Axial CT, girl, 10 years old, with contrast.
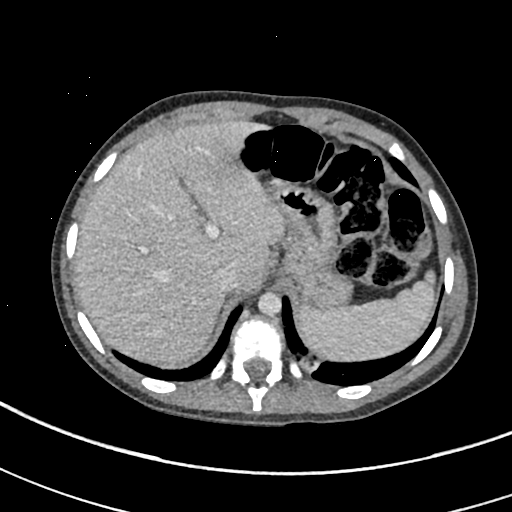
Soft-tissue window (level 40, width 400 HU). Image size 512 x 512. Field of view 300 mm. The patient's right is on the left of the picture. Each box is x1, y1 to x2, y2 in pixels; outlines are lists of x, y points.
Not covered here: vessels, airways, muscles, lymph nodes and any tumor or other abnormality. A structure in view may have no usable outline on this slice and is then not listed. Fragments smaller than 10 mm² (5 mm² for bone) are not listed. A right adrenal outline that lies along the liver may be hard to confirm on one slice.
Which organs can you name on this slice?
Liver, right lung, large intestine, spinal canal, stomach, left lung and spleen.
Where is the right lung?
Outline [237, 308, 239, 308, 240, 311, 231, 326, 229, 338, 223, 352, 211, 369, 200, 377, 194, 377, 192, 379, 161, 379, 159, 377, 153, 377, 131, 367, 118, 356, 121, 355, 130, 360, 134, 360, 139, 364, 145, 364, 160, 370, 183, 370, 185, 368, 189, 368, 203, 360, 214, 349, 226, 327, 226, 323, 230, 315].
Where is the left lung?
Outline [285, 299, 287, 300, 289, 308, 291, 310, 291, 320, 293, 323, 293, 327, 297, 337, 303, 346, 302, 350, 292, 350, 288, 344, 286, 333, 284, 330, 286, 326, 282, 318, 282, 305]; outline [428, 329, 430, 330, 428, 337, 419, 350, 403, 364, 381, 377, 364, 383, 341, 385, 338, 383, 321, 381, 313, 375, 320, 366, 326, 362, 334, 364, 353, 364, 355, 362, 382, 360, 389, 356, 399, 354, 415, 344]; x1=392 y1=160 x2=413 y2=181.
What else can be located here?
- Liver: outline [218, 121, 249, 121, 269, 126, 253, 129, 241, 138, 237, 161, 278, 207, 285, 231, 269, 252, 261, 286, 251, 291, 230, 291, 225, 296, 217, 323, 204, 349, 194, 358, 174, 367, 151, 365, 107, 344, 87, 316, 75, 277, 80, 226, 97, 189, 130, 148, 169, 130]
- Large intestine: outline [288, 122, 309, 126, 342, 145, 356, 144, 373, 150, 381, 157, 391, 183, 407, 186, 418, 193, 431, 230, 432, 243, 429, 255, 421, 262, 413, 280, 402, 286, 381, 288, 339, 274, 332, 265, 338, 242, 339, 214, 331, 201, 312, 187, 275, 183, 244, 166, 239, 152, 242, 140, 253, 131]
- Spinal canal: outline [253, 359, 262, 359, 266, 361, 269, 365, 268, 374, 260, 380, 252, 379, 246, 371, 247, 363]
- Stomach: outline [285, 187, 308, 190, 331, 208, 335, 222, 335, 244, 330, 266, 353, 288, 347, 302, 332, 307, 314, 305, 303, 296, 296, 282, 284, 269, 282, 259, 289, 244, 289, 226, 273, 192]
- Spleen: outline [428, 268, 433, 269, 436, 275, 432, 306, 418, 334, 404, 348, 374, 359, 329, 361, 316, 356, 305, 344, 298, 325, 301, 299, 319, 309, 392, 299, 400, 290, 411, 288, 421, 280]
- Bones: x1=66 y1=224 x2=77 y2=257; outline [79, 312, 81, 312, 89, 322, 98, 337, 103, 352, 101, 352, 94, 346, 82, 329, 78, 321]; x1=94 y1=153 x2=115 y2=180; outline [144, 378, 150, 378, 172, 383, 175, 388, 169, 392, 156, 392, 148, 389, 142, 383, 142, 380]; x1=212 y1=361 x2=224 y2=379; outline [252, 320, 268, 324, 279, 336, 280, 351, 278, 358, 281, 363, 281, 377, 272, 385, 266, 381, 266, 377, 271, 371, 272, 363, 257, 354, 242, 363, 243, 369, 249, 378, 247, 382, 242, 384, 232, 377, 233, 362, 236, 354, 234, 346, 235, 338, 238, 334, 237, 332, 244, 322, 249, 323]; x1=248 y1=387 x2=267 y2=410; x1=291 y1=364 x2=300 y2=377; outline [364, 385, 369, 386, 370, 390, 365, 395, 359, 398, 344, 398, 338, 395, 337, 393, 339, 390, 343, 388]; x1=389 y1=143 x2=403 y2=159; outline [438, 327, 441, 328, 441, 332, 434, 346, 421, 360, 413, 364, 412, 363, 415, 358, 435, 329]; outline [430, 190, 435, 192, 443, 204, 445, 210, 445, 221, 443, 222, 438, 218, 432, 207, 428, 193]; x1=444 y1=258 x2=453 y2=292
- Skin surface: outline [203, 90, 341, 100, 386, 116, 419, 144, 459, 207, 477, 269, 477, 305, 471, 334, 458, 360, 440, 379, 407, 399, 352, 423, 262, 427, 202, 421, 150, 409, 110, 384, 81, 357, 64, 329, 52, 288, 52, 243, 66, 199, 91, 158, 131, 117, 168, 96]